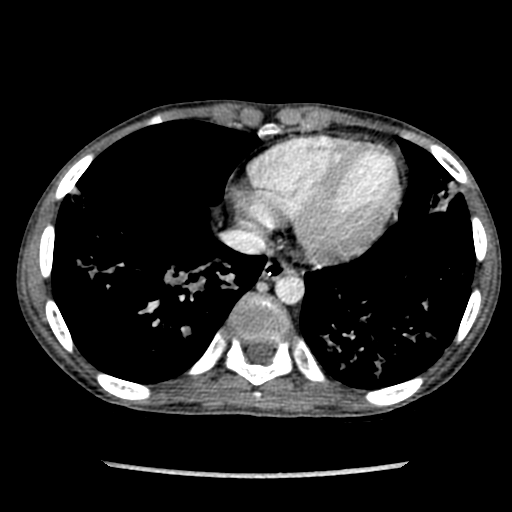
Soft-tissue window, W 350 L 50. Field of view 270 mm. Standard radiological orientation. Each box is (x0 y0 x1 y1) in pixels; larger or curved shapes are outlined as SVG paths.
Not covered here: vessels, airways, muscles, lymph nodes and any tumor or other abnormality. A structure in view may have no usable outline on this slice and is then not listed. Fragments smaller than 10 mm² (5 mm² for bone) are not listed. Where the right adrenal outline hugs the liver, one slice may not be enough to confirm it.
CT, axial slice, boy aged 12, IV contrast given.
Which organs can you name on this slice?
Right lung, heart, spinal canal, esophagus and left lung.
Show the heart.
Outline M319 131L366 134L392 143L405 161V183L391 221L371 246L341 263L314 267L274 253L249 238L227 210L225 189L236 167L259 147L285 136Z.
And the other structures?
Right lung: outline M174 120L206 122L256 137L257 140L227 176L220 200L206 204L207 227L216 240L234 252L263 256L265 262L255 282L238 297L203 352L186 369L160 381L141 383L99 369L74 342L52 289L56 222L66 199L79 210L86 208V195L77 184L105 150L143 128Z with a hole M216 255L232 265L231 270L240 286L236 292L219 288L220 282L213 266L204 272L211 278L206 283L207 290L197 292L192 302L187 299L179 302L175 295L179 291L176 288L168 291L156 275H161L171 263L179 269H188Z with a hole M77 257L85 263H95L99 269L121 260L126 266L118 268L114 274H97L89 284L87 273L75 266Z with a hole M160 296L162 304L150 316L136 313L149 299Z with a hole M156 317L166 323L163 330L160 326L153 328L150 325Z with a hole M184 323H188L193 331L186 340L179 334V327Z
Spinal canal: (248 341 272 361)
Esophagus: (263 255 286 280)
Left lung: outline M401 139L428 152L450 176L441 189L431 193L427 201L429 215L445 212L457 196L462 197L471 224L475 255L473 275L457 329L429 366L391 385L354 387L325 369L302 333L300 314L306 293L304 276L307 272L357 260L399 221L410 183V167L399 143Z with a hole M426 297L430 300L427 312L419 303Z with a hole M368 311L374 312L368 326L379 340L377 343L367 342L369 337L357 322L358 317Z with a hole M428 328L437 342L427 340L421 334L414 344L401 335L403 331L411 333Z with a hole M350 329L356 334L354 345H362L367 353L360 354L347 370L340 371L335 357L325 351L323 341L315 334L329 331L331 339L339 343L342 341L339 334Z with a hole M377 351L387 360L378 381L372 373L375 368L372 360Z; (338 344 350 361)
Bones: (39 226 53 276); outline M49 301L53 302L56 306L69 332L71 339L70 350L65 348L59 341L47 319L46 305Z; outline M86 156L91 157L89 164L79 176L73 187L61 197H57L56 192L59 183L63 177L77 162Z; (98 375 148 399); outline M217 334L223 341L219 355L208 369L199 373H191L190 372L192 368L204 355Z; outline M234 340L238 342L244 361L247 364L260 365L265 367L273 363V359L278 351L279 345L286 344L290 358V369L287 372L277 375L260 384L256 385L252 383L227 365V354L232 347Z; outline M301 341L307 348L321 373L323 377L321 380L310 379L298 368L294 359V349L296 345Z; outline M415 379L421 380V383L418 388L411 395L395 403L381 405L373 403L367 398V395L370 392Z; outline M432 146H438L446 151L460 165L466 176V180L464 182L457 180L440 163L432 152Z; outline M476 291L480 295L478 311L467 333L462 339L459 340L458 334L462 318L471 295Z; (473 218 486 259)
Skin surface: outline M203 100L312 102L375 112L427 134L462 161L474 178L495 226L501 257V280L495 309L483 336L449 380L408 405L363 417L277 419L171 415L137 411L103 401L73 380L50 358L28 327L16 290L19 249L38 200L64 165L102 135L155 108Z